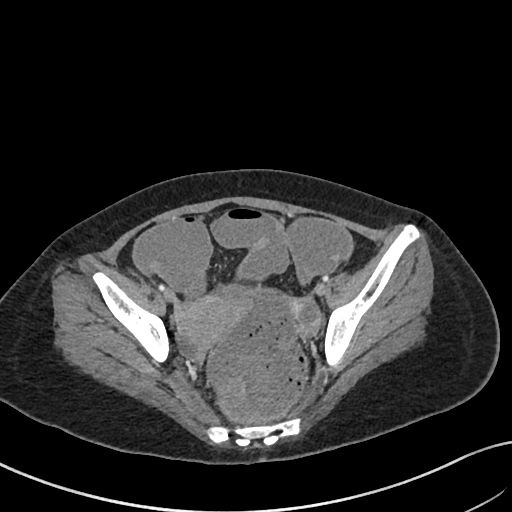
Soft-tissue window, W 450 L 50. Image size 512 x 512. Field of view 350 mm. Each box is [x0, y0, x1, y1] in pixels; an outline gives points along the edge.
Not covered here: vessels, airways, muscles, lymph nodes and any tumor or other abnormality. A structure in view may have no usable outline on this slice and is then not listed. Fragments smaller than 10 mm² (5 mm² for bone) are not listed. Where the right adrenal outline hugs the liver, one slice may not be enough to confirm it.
Axial CT, female aged 15, with contrast.
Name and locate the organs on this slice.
[{"structure": "large intestine", "location": ["outline 238,207 270,214 286,227 292,221 307,216 332,220 350,232 353,252 336,269 315,276 306,286 300,283 292,261 281,274 253,281 235,277 249,250 228,249 212,236 212,251 205,267 207,289 190,302 184,301 183,295 164,280 147,275 134,264 133,244 144,231 169,220 194,216 205,225 211,236 211,222 227,210", "outline 220,283 254,286 295,296 299,338 262,356 215,393 207,374 210,350 254,305 251,300 210,294 211,289"]},
{"structure": "rectum", "location": ["outline 292,344 298,344 303,349 308,362 307,382 295,407 281,419 269,423 231,423 218,406 220,394 257,362"]},
{"structure": "uterus and cervix", "location": ["outline 208,295 244,300 251,302 252,305 216,341 203,349 193,339 179,330 175,320 174,307 177,304 194,302"]},
{"structure": "gonads (ovaries)", "location": ["[177, 332, 199, 358]", "[296, 297, 320, 338]"]},
{"structure": "skeleton", "location": ["outline 98,272 108,277 141,308 154,314 162,321 168,340 168,352 163,361 156,360 111,312 93,278", "[209, 427, 227, 442]", "outline 295,419 299,420 299,430 297,433 282,435 281,434 283,430 281,428 276,428 266,436 276,436 277,439 273,443 265,443 263,437 252,438 246,445 239,445 236,442 238,439 245,438 243,435 236,431 238,429 257,426 275,426", "outline 409,225 415,227 419,235 405,247 380,294 360,318 339,361 331,365 326,358 325,336 332,312 349,303 359,294 389,247 404,228"]},
{"structure": "outer skin contour", "location": ["outline 250,168 321,178 411,208 430,218 473,269 493,305 499,327 499,352 486,383 468,400 451,409 377,437 298,459 248,465 210,465 117,451 36,421 0,401 1,294 55,239 93,214 159,182 190,174"]}]